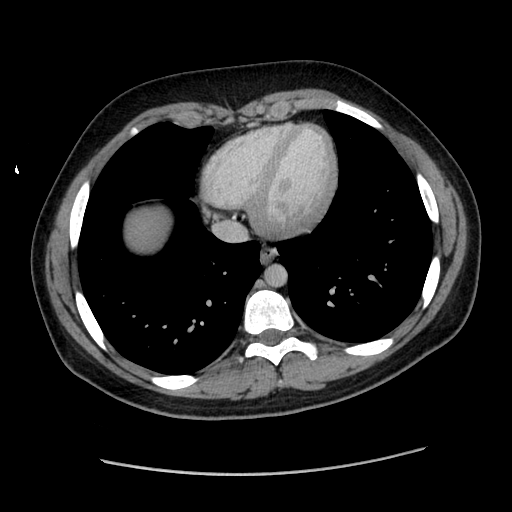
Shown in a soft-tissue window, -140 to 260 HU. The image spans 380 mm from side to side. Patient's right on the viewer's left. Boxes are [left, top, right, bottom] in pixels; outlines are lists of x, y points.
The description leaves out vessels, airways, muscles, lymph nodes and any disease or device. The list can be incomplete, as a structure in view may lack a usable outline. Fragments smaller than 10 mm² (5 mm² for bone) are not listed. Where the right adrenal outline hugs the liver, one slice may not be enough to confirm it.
Axial CT, 16 y, male, contrast-enhanced.
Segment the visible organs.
Spinal canal: [260, 329, 280, 344]. Right lung: outline 160,122 170,122 187,130 203,126 212,128 211,137 195,169 193,190 187,199 195,207 200,224 218,240 259,250 259,274 245,295 233,337 214,359 189,373 162,373 125,357 102,330 84,294 78,269 80,233 98,177 114,154 129,140 with a hole 146,197 168,197 178,213 178,227 161,254 150,260 140,260 129,256 121,247 119,224 127,205 with a hole 208,298 212,301 209,308 205,304 with a hole 193,317 196,327 188,334 185,330. Left lung: outline 327,110 370,126 395,149 417,185 431,229 431,257 413,308 392,329 369,341 343,341 311,327 292,304 288,270 280,262 278,243 299,241 311,234 328,213 338,190 340,163 336,141 324,118 with a hole 369,273 378,278 382,288 366,277 with a hole 332,285 336,286 336,292 331,296 327,291 with a hole 329,299 336,305 334,308 325,304. Heart at outline 280,120 312,122 330,132 337,151 337,182 328,208 311,230 297,237 261,242 256,239 250,220 243,211 221,209 201,200 196,191 196,179 206,154 222,135 244,126. The esophagus is at [260, 249, 272, 260]. Liver: [123, 204, 171, 253]. Skeleton: outline 86,183 88,186 87,201 83,211 77,241 73,246 71,244 69,235 70,214 78,192; outline 77,294 80,294 84,298 93,317 99,326 102,333 101,340 104,347 100,346 96,342 86,328 76,303; [132, 128, 137, 133]; [153, 375, 195, 390]; [245, 290, 292, 334]; outline 290,337 293,337 301,342 312,345 315,348 315,359 311,359 304,352 295,349 286,352 277,364 275,364 266,357 257,355 247,356 245,354 245,351 252,343 261,343 265,346 276,346; outline 338,101 365,112 371,116 379,124 379,126 371,125 349,113 338,110 336,108 338,105; outline 384,339 391,340 391,343 384,350 376,354 365,356 355,355 348,353 346,350 348,348 360,344 365,344; outline 419,175 427,182 433,193 438,210 437,221 433,220 426,210 418,184; outline 435,258 437,258 439,262 438,280 433,295 425,306 423,296 424,283 432,261. Outer skin contour: outline 284,60 330,62 366,76 420,119 456,161 473,192 481,229 477,288 467,319 445,344 390,380 342,401 296,413 216,421 182,419 152,413 104,393 74,374 58,355 32,282 30,254 34,230 60,170 92,119 114,98 134,86 181,72.